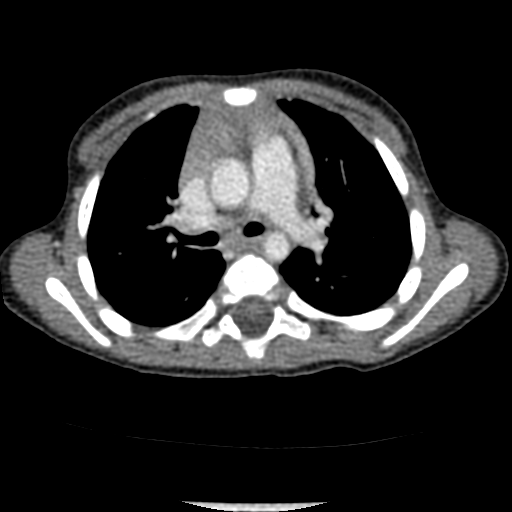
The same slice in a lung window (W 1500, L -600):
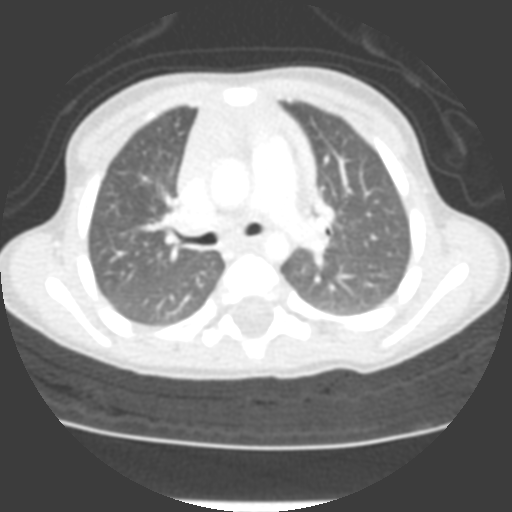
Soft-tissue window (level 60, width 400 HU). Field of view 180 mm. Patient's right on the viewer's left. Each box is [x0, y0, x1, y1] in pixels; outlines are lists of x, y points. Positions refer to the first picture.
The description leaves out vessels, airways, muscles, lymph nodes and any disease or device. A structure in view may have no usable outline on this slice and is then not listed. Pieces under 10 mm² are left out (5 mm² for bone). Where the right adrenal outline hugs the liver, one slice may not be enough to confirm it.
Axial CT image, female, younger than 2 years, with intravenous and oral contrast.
Structures:
- Spinal canal: outline 252,299 259,300 266,304 271,315 270,323 267,328 258,332 244,331 237,324 234,316 236,309 240,304
- Right lung: outline 178,106 195,108 197,113 183,150 175,195 165,193 163,199 168,211 159,220 142,228 148,232 164,231 164,240 171,247 171,260 176,259 181,248 199,252 214,250 219,253 224,266 212,291 192,313 170,323 141,323 123,315 100,290 90,259 88,234 98,192 111,161 137,130
- Left lung: outline 283,102 304,102 343,119 377,153 399,196 409,228 409,257 394,291 368,309 350,311 316,305 305,299 280,269 299,249 309,252 320,269 330,244 328,231 336,217 334,209 322,195 324,188 318,185 316,159 310,142 300,124 282,106 with a hole 337,155 346,160 344,166 351,190 349,193 341,183
- Thymus: outline 265,103 276,104 291,120 291,125 242,141 200,164 194,164 187,159 186,148 195,122 202,111 210,108 246,107
- Esophagus: [243, 239, 255, 250]
- Skeleton: outline 50,277 56,278 65,287 91,326 108,339 108,345 103,345 96,340 63,304 49,294 45,283 47,279; [78, 177, 98, 235]; [78, 257, 96, 298]; [100, 308, 130, 336]; outline 209,300 213,302 215,306 215,312 191,338 188,340 168,339 158,334 160,331 166,328 179,324 191,318 199,312; [202, 315, 239, 346]; outline 247,255 261,258 276,274 278,278 277,281 263,295 249,294 233,303 224,302 224,296 231,292 224,282 224,277 233,264; [224, 88, 255, 105]; [244, 339, 264, 358]; outline 278,307 281,308 288,316 292,316 300,322 305,323 309,326 309,335 306,339 304,340 296,338 283,332 278,333 273,337 266,337 268,329 274,320 274,310; [288, 292, 330, 317]; [338, 308, 392, 330]; outline 377,139 387,147 399,163 408,184 407,191 405,193 402,193 399,189 382,158 375,143; outline 461,263 464,263 468,269 468,272 464,279 456,286 447,291 406,334 389,345 384,344 384,341 388,337 405,326 422,309 442,280 453,268; [399, 268, 420, 302]; [410, 211, 425, 258]
- Outer skin contour: outline 288,68 334,72 360,82 383,97 408,125 439,195 451,207 488,228 510,248 510,283 478,316 441,341 378,368 335,369 297,376 198,378 145,373 82,353 49,337 1,303 1,247 37,227 55,212 64,194 68,154 74,136 97,109 120,93 157,78